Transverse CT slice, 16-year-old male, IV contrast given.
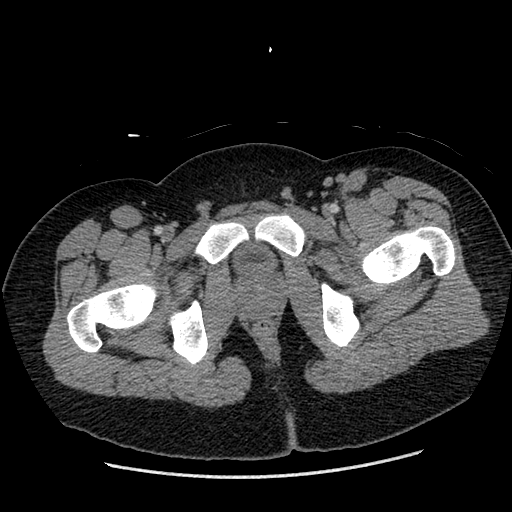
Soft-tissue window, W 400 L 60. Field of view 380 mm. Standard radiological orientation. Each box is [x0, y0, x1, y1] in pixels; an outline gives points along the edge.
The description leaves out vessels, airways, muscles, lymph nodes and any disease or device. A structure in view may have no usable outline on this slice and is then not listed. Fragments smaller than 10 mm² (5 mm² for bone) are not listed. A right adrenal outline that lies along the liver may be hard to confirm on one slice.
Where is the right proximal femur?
Outline 135,285 147,285 154,291 153,305 146,317 138,323 126,327 111,327 95,321 93,324 101,340 100,347 94,352 80,348 68,331 67,315 87,297.
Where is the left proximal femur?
Outline 425,226 439,228 451,241 454,260 448,273 443,275 435,273 432,259 422,251 417,266 400,279 377,282 366,274 362,262 372,251 398,236 413,233.
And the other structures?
- Urinary bladder: [233, 241, 275, 280]
- Other bones: [170, 302, 207, 363]; [197, 223, 247, 263]; [256, 216, 303, 255]; [322, 285, 358, 345]
- Skin surface: outline 252,142 288,146 319,158 333,158 383,146 410,148 452,168 475,187 511,246 509,297 493,349 475,386 454,409 396,437 356,449 292,453 267,461 197,461 161,457 125,449 69,427 53,411 32,379 18,349 2,297 1,285 18,246 53,206 81,188 122,178 159,180 199,154